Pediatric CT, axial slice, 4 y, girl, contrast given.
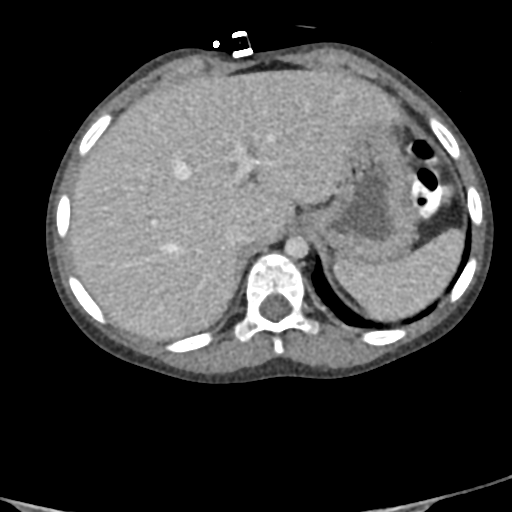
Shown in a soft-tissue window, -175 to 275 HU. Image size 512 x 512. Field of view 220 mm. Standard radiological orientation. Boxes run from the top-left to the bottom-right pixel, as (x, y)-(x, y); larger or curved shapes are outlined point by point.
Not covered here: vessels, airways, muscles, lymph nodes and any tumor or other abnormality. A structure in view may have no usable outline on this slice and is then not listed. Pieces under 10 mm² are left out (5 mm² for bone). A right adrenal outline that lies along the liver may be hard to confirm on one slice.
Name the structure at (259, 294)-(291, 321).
Spinal canal.
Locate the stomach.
Outline (379, 123) (396, 134) (412, 174) (410, 200) (417, 237) (403, 257) (385, 263) (367, 263) (334, 253) (317, 231) (307, 224) (298, 223) (298, 220) (306, 211) (332, 202) (349, 142) (361, 130).
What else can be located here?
- Liver: outline (286, 70) (326, 71) (367, 82) (388, 92) (397, 101) (401, 113) (393, 119) (367, 125) (351, 136) (343, 151) (337, 185) (329, 198) (296, 203) (291, 221) (285, 227) (245, 248) (239, 259) (233, 294) (222, 314) (210, 326) (180, 339) (158, 341) (110, 323) (77, 274) (69, 247) (80, 173) (95, 146) (128, 107) (166, 86) (190, 80)
- Left lung: outline (317, 270) (319, 270) (321, 273) (321, 277) (333, 293) (333, 295) (347, 310) (358, 319) (356, 323) (346, 322) (322, 298) (316, 290) (316, 286) (312, 278)
- Spleen: outline (453, 228) (461, 232) (462, 245) (451, 276) (430, 302) (405, 317) (380, 319) (371, 315) (346, 290) (334, 271) (334, 263) (341, 257) (369, 265) (397, 262)
- Large intestine: outline (418, 137) (427, 140) (437, 153) (441, 180) (445, 183) (452, 182) (454, 185) (454, 196) (450, 205) (445, 209) (438, 210) (431, 221) (423, 224) (418, 221) (412, 201) (415, 175) (404, 150) (404, 146) (408, 141)
- Bones: (56, 196)-(70, 235); outline (70, 278) (76, 279) (82, 285) (88, 295) (99, 308) (103, 321) (99, 321) (94, 318) (85, 310) (78, 301) (70, 286); (80, 115)-(110, 154); (168, 334)-(210, 352); outline (270, 254) (283, 256) (291, 263) (303, 287) (299, 312) (311, 326) (311, 329) (307, 331) (298, 327) (289, 327) (281, 331) (262, 329) (243, 341) (237, 336) (236, 327) (247, 317) (248, 279) (252, 268) (258, 261) with a hole (275, 289) (283, 294) (294, 307) (291, 314) (277, 323) (263, 318) (258, 312) (260, 302); (364, 330)-(404, 345); (431, 119)-(459, 157); (451, 260)-(475, 300); (467, 187)-(481, 223)
- Skin surface: outline (308, 42) (347, 44) (388, 62) (422, 88) (467, 141) (485, 179) (493, 218) (487, 271) (467, 312) (446, 333) (416, 351) (362, 373) (331, 379) (275, 377) (241, 383) (202, 383) (141, 367) (97, 345) (66, 310) (52, 279) (46, 251) (48, 200) (64, 153) (76, 131) (121, 82) (146, 62) (167, 52) (199, 48) (243, 57) (261, 50)